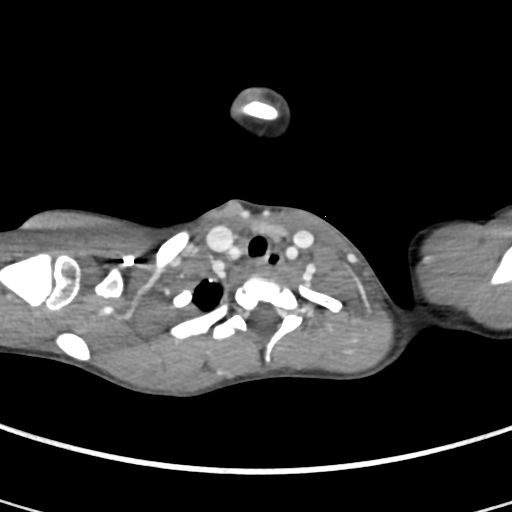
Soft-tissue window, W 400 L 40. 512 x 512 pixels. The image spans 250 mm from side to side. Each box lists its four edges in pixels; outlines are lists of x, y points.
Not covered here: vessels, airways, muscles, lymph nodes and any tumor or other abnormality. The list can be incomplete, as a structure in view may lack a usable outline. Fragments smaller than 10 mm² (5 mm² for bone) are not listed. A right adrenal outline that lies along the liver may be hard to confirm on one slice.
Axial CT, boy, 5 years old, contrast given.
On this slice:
Right lung: left=194, top=281, right=221, bottom=309
Vertebral canal: left=247, top=305, right=280, bottom=335
Esophagus: left=265, top=251, right=283, bottom=267
Bone: outline (40, 254) (45, 254) (50, 258) (52, 291) (56, 286) (54, 269) (60, 256) (67, 256) (75, 262) (78, 268) (80, 277) (75, 295) (69, 302) (57, 309) (50, 309) (45, 300) (38, 305) (32, 305) (1, 281) (2, 269); left=57, top=333, right=89, bottom=359; left=95, top=269, right=122, bottom=297; left=104, top=307, right=111, bottom=313; outline (182, 232) (187, 234) (188, 237) (185, 246) (170, 262) (165, 264) (159, 270) (157, 265) (157, 253) (159, 249) (169, 239); outline (224, 305) (226, 307) (225, 313) (219, 319) (211, 324) (206, 331) (197, 334) (192, 334) (184, 338) (178, 338) (171, 332) (172, 329) (176, 326) (186, 321) (206, 315); left=173, top=290, right=191, bottom=307; outline (235, 315) (239, 315) (242, 318) (246, 328) (243, 330) (235, 327) (233, 329) (233, 333) (227, 337) (215, 338) (213, 336) (214, 329); left=235, top=278, right=296, bottom=309; left=246, top=103, right=274, bottom=117; outline (284, 314) (293, 314) (300, 317) (301, 321) (295, 328) (285, 333) (274, 343) (268, 354) (269, 359) (266, 359) (268, 353) (268, 344) (281, 327) (282, 322) (284, 320); outline (300, 286) (304, 286) (312, 291) (324, 294) (337, 300) (341, 304) (341, 307) (336, 312) (334, 312) (326, 306) (308, 299) (300, 292); outline (510, 248) (510, 280) (500, 283) (493, 283) (492, 278) (499, 267) (504, 255)
Body surface (skin): outline (233, 200) (289, 206) (318, 216) (355, 245) (381, 282) (398, 297) (404, 297) (408, 292) (408, 250) (412, 239) (421, 230) (444, 220) (473, 219) (510, 207) (510, 338) (492, 339) (461, 331) (423, 327) (392, 363) (372, 375) (357, 379) (263, 378) (191, 397) (140, 393) (58, 361) (1, 352) (1, 230) (17, 226) (41, 212) (60, 208) (89, 210) (163, 226) (188, 220); outline (250, 85) (270, 86) (287, 99) (292, 111) (292, 123) (288, 133) (282, 139) (273, 142) (256, 139) (240, 129) (229, 118) (227, 111) (232, 99) (240, 89)